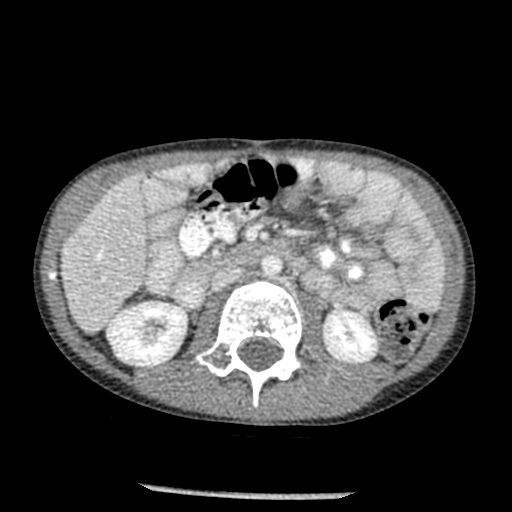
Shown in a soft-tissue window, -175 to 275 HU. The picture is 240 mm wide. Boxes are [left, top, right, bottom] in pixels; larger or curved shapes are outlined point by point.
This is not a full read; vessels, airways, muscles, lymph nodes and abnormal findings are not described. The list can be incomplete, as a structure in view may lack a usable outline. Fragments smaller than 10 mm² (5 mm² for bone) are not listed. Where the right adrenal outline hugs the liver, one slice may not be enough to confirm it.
Axial CT image, male, 6 years old, with intravenous and oral contrast.
On this slice:
The vertebral canal is at [238, 338, 281, 372]. Liver: outline 138,172 146,216 144,276 98,331 85,332 76,324 66,296 61,267 62,247 100,196; area 20.5 cm². Duodenum at outline 241,242 294,250 310,262 310,266 305,271 298,271 279,256 263,256 258,259 256,269 241,265 228,265 218,270 211,279 207,295 200,308 189,307 170,299 178,280 190,263 199,259 226,256 235,245; area 6.7 cm². Small bowel: outline 227,156 234,157 188,192 183,204 183,215 174,235 175,244 185,264 168,295 151,294 144,283 149,262 148,210 142,181 144,177 165,166; outline 262,152 354,164 388,172 400,180 422,208 441,245 445,273 439,309 434,312 413,305 404,295 395,293 375,303 368,314 359,307 325,299 305,290 300,277 315,265 308,245 345,236 349,231 340,224 340,217 355,199 332,197 314,186 294,211 285,209 278,202 300,185 300,170 288,159 274,159; area 46.6 cm². Large bowel: outline 249,155 292,164 299,175 297,185 268,210 244,225 231,243 216,242 198,257 186,258 177,238 188,211 189,197 234,161; outline 397,296 402,296 410,307 425,311 433,316 415,355 402,363 389,361 380,354 380,337 372,320 373,311 377,305; area 21.1 cm². Right kidney at outline 148,301 167,302 183,309 187,314 185,336 179,349 167,361 152,366 129,365 118,359 110,350 105,331 119,311 130,305; area 9.5 cm². Left kidney at [322, 309, 378, 363]; area 5.4 cm². Bone: [49, 273, 55, 279]; outline 258,282 279,286 292,295 301,315 301,334 294,350 299,367 285,380 277,376 268,377 261,384 255,406 252,382 246,372 234,368 220,376 201,364 196,357 215,343 224,306 233,291 with a hole 254,334 272,337 284,349 280,360 260,372 248,367 236,352 241,341. Body surface (skin) at outline 200,138 307,138 348,142 389,152 430,174 446,191 462,219 472,249 475,273 469,328 448,366 419,391 383,411 356,421 323,427 260,427 178,417 120,397 76,368 48,333 34,292 36,243 51,203 72,178 102,158 133,148.